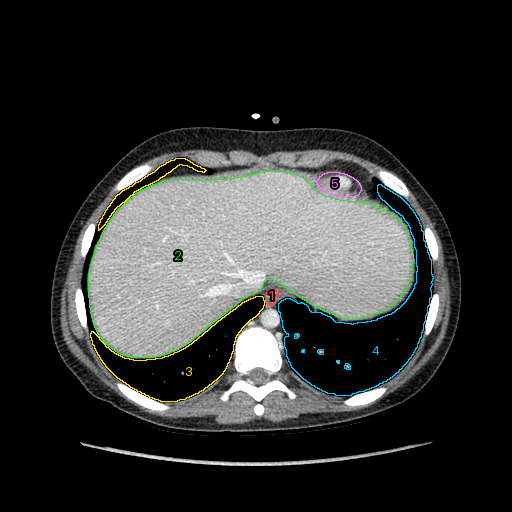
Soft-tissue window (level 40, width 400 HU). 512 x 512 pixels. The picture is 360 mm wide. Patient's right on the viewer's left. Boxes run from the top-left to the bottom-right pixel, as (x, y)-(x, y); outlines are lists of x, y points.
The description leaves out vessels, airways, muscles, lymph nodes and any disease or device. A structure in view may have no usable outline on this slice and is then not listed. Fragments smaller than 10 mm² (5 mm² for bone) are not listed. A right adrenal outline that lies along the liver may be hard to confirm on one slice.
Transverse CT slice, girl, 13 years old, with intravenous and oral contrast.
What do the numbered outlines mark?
1: esophagus
2: liver
3: right lung
4: left lung
5: heart
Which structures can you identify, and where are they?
Spinal canal: (248, 368)-(268, 384)
Right lung: outline (255, 296) (263, 297) (263, 308) (236, 336) (223, 373) (203, 390) (177, 401) (154, 399) (117, 378) (100, 359) (90, 337) (93, 331) (107, 347) (125, 358) (161, 358) (184, 348) (242, 302); outline (175, 158) (185, 158) (206, 170) (202, 172) (197, 171) (186, 165) (178, 165) (158, 180) (135, 191) (114, 210) (105, 224) (98, 230) (98, 224) (102, 215) (117, 194) (153, 172) (159, 166); about 38.3 cm² on this slice
Left lung: outline (378, 184) (400, 196) (419, 220) (431, 259) (431, 297) (417, 347) (402, 368) (374, 387) (351, 395) (335, 395) (311, 385) (291, 367) (284, 347) (284, 337) (288, 334) (282, 327) (278, 303) (290, 298) (306, 304) (312, 312) (321, 312) (336, 322) (352, 324) (390, 314) (406, 300) (416, 282) (414, 239) (403, 217) (378, 195); about 57.2 cm² on this slice
Heart: (316, 172)-(361, 196); about 4.3 cm² on this slice
Esophagus: (265, 289)-(278, 305)
Liver: outline (263, 171) (294, 173) (326, 196) (369, 203) (393, 214) (405, 227) (413, 254) (411, 275) (402, 295) (379, 312) (347, 319) (312, 305) (275, 280) (266, 279) (260, 290) (243, 298) (174, 351) (155, 357) (130, 357) (108, 346) (92, 321) (88, 273) (100, 236) (115, 212) (138, 191) (164, 180) (224, 179); about 204.3 cm² on this slice
Skeleton: (75, 290)-(86, 326); outline (91, 224) (94, 226) (93, 236) (86, 253) (82, 255) (81, 243) (83, 235); outline (146, 165) (149, 167) (149, 169) (144, 175) (129, 185) (121, 189) (118, 189) (118, 184) (127, 174) (136, 168); outline (120, 385) (124, 385) (166, 407) (163, 410) (152, 410) (140, 405) (125, 395) (119, 388); outline (236, 381) (243, 381) (250, 386) (255, 386) (257, 388) (269, 382) (279, 381) (286, 387) (287, 390) (283, 391) (275, 389) (269, 392) (258, 401) (247, 392) (240, 389) (237, 391) (229, 392) (227, 395) (227, 399) (223, 400) (222, 397) (224, 394) (230, 390) (230, 388); (235, 327)-(281, 372); (254, 404)-(264, 415); outline (380, 388) (384, 390) (383, 393) (373, 401) (366, 404) (353, 406) (348, 405) (346, 403) (347, 400) (360, 393); outline (380, 172) (386, 172) (396, 177) (405, 186) (408, 192) (407, 194) (401, 194) (388, 186) (380, 176); (425, 228)-(438, 258); outline (435, 295) (437, 295) (438, 297) (438, 309) (435, 321) (431, 329) (427, 333) (426, 320) (432, 298)
Outer skin contour: outline (200, 126) (256, 128) (261, 131) (333, 128) (354, 132) (388, 150) (424, 188) (439, 209) (451, 235) (459, 264) (461, 299) (457, 326) (449, 348) (437, 370) (416, 393) (379, 413) (320, 427) (260, 432) (186, 431) (144, 421) (94, 397) (68, 368) (52, 334) (50, 300) (58, 254) (75, 215) (95, 186) (136, 146) (169, 130)